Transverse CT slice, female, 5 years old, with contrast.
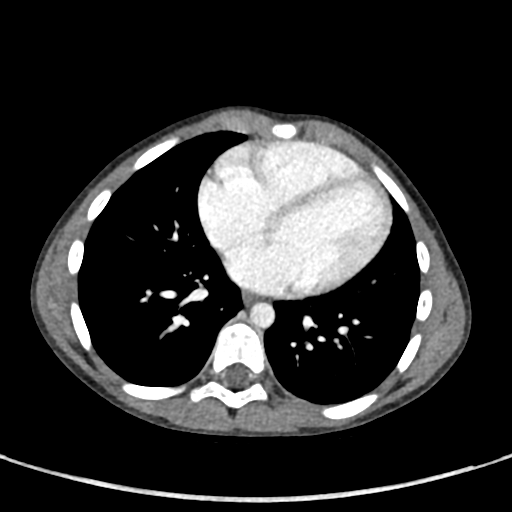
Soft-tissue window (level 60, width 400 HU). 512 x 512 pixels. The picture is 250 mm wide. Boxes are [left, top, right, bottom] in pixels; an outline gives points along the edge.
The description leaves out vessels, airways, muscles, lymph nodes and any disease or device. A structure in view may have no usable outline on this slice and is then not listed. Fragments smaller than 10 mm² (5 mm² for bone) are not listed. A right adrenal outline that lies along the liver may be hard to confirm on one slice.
Anatomy:
[{"structure": "right lung", "location": ["outline 217,132 240,134 244,139 225,148 208,165 197,185 195,207 207,244 215,253 225,277 237,287 241,306 221,324 207,358 192,377 174,385 135,383 115,371 92,342 78,290 84,247 96,219 110,199 139,170 193,138 with a hole 174,218 180,223 180,241 177,244 165,239 171,234 with a hole 206,272 210,275 206,285 210,290 209,296 201,305 191,302 181,309 190,320 190,326 168,334 159,342 157,335 176,312 175,304 196,286 193,279 with a hole 148,285 155,290 175,289 180,295 175,300 164,300 156,295 150,299 149,305 139,304 137,301"], "area": "60.2 cm²"},
{"structure": "heart", "location": ["outline 260,139 311,142 337,150 367,171 385,193 391,215 383,241 362,267 335,287 297,298 248,290 230,277 209,240 198,207 200,186 206,173 229,149"], "area": "56.7 cm²"},
{"structure": "spinal canal", "location": ["[225, 364, 248, 387]"]},
{"structure": "esophagus", "location": ["[243, 292, 259, 305]"]},
{"structure": "left lung", "location": ["outline 395,205 403,211 409,223 419,271 415,314 397,362 374,387 344,401 318,403 297,395 280,382 266,352 264,337 276,321 275,304 328,298 349,288 376,262 386,245 394,224 with a hole 301,313 310,313 318,329 305,334 299,317 with a hole 351,317 362,321 359,326 352,326 348,333 356,352 356,366 351,348 342,336 340,342 344,349 341,352 331,343 331,338 337,333 335,328 with a hole 318,333 328,338 325,344 315,341 with a hole 292,339 309,339 314,350 295,350 289,346"], "area": "35.2 cm²"},
{"structure": "bones", "location": ["[67, 240, 83, 273]", "outline 73,303 76,304 79,308 85,326 87,328 89,335 88,349 82,345 73,325 71,317 71,306", "[87, 190, 110, 220]", "[123, 384, 181, 399]", "outline 172,139 175,139 176,141 168,149 141,167 134,167 137,160 149,149", "outline 210,382 215,382 233,393 242,392 255,384 259,384 265,392 266,397 264,399 250,400 239,407 227,405 219,398 213,395 202,397 197,401 192,400 192,392 205,386", "[214, 323, 263, 373]", "[272, 125, 295, 138]", "outline 369,395 375,395 376,397 366,408 354,415 334,419 327,417 323,413 324,410 328,408 345,404", "outline 375,166 387,175 399,188 408,206 407,210 405,210 400,205 377,176 374,170", "[398, 334, 420, 371]", "[417, 242, 429, 272]", "[417, 290, 432, 320]"]},
{"structure": "skin surface", "location": ["outline 234,105 318,114 350,126 391,157 437,220 465,280 471,310 470,329 453,365 433,386 409,403 357,427 321,435 219,437 175,431 137,418 106,400 74,375 44,339 31,306 32,276 46,239 72,201 106,165 144,138 192,115"]}]